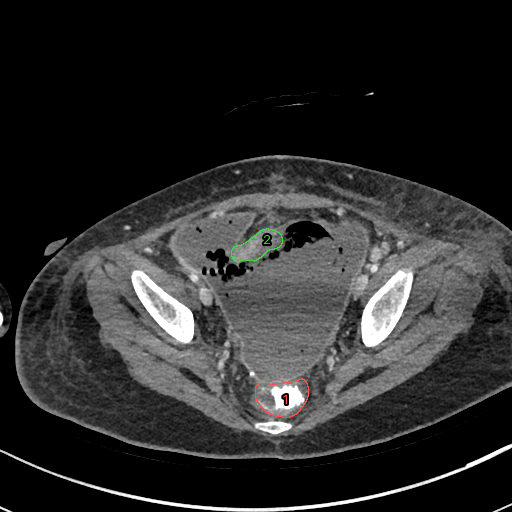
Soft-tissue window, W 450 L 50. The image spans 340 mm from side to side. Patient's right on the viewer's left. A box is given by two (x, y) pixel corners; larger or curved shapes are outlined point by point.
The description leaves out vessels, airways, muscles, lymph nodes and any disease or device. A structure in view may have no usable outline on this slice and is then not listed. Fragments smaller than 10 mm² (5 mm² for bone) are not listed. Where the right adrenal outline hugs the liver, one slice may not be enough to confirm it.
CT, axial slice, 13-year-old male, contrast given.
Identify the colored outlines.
1: rectum
2: small intestine
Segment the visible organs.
Small intestine: outline (266, 228) (275, 230) (281, 234) (282, 243) (279, 247) (268, 250) (261, 257) (254, 261) (243, 259) (237, 262) (232, 258) (231, 250) (234, 246) (244, 243) (260, 230)
Rectum: outline (301, 378) (307, 383) (308, 396) (300, 410) (292, 416) (282, 417) (272, 415) (266, 412) (255, 398) (255, 386) (259, 383) (275, 384) (294, 381)
Skeleton: outline (135, 270) (143, 272) (156, 285) (183, 304) (192, 313) (194, 329) (193, 336) (188, 342) (181, 342) (170, 335) (146, 309) (132, 283) (131, 277); outline (270, 421) (279, 421) (286, 424) (290, 424) (291, 426) (288, 429) (278, 433) (271, 433) (269, 431) (265, 431) (256, 427) (256, 424) (262, 424); outline (399, 270) (406, 273) (411, 272) (412, 275) (411, 287) (401, 315) (384, 339) (374, 346) (367, 346) (363, 342) (361, 335) (361, 319) (364, 308) (371, 297)
Outer skin contour: outline (276, 154) (342, 162) (411, 180) (468, 202) (508, 226) (511, 229) (511, 388) (439, 423) (397, 439) (299, 461) (227, 461) (143, 449) (52, 415) (36, 405) (18, 378) (11, 318) (46, 262) (50, 247) (77, 236) (113, 212) (200, 172) (238, 160)